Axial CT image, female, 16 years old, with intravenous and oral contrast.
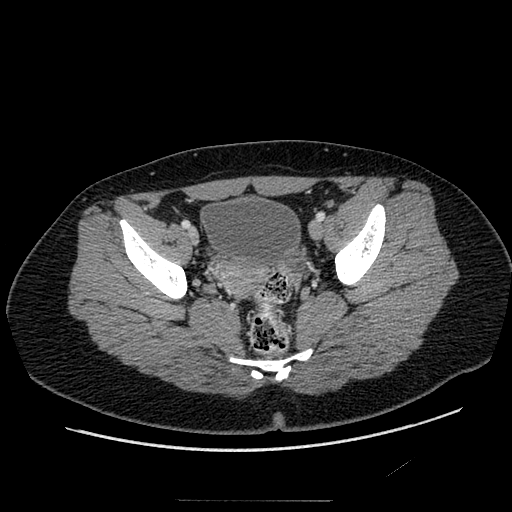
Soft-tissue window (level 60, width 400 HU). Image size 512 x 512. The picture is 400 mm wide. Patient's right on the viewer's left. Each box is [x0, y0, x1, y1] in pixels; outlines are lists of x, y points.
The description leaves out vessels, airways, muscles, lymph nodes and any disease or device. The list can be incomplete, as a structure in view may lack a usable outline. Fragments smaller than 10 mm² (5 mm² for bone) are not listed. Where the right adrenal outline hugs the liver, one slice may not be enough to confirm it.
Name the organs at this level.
Large bowel, bladder, rectum, uterus with cervix and gonad.
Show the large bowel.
At [255, 268, 292, 305].
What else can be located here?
- Bladder: outline 242,197 272,200 294,213 299,222 300,236 298,244 288,256 265,263 228,257 212,247 200,219 202,207
- Rectum: [250, 304, 289, 356]
- Uterus with cervix: [217, 259, 267, 297]
- Gonad: [287, 251, 305, 279]
- Bone: outline 123,219 157,254 181,267 185,274 187,286 185,293 181,297 171,297 160,291 132,263 125,250 123,232 120,225 120,221; outline 309,349 311,349 312,351 307,359 300,360 293,358 282,366 283,368 289,366 291,369 288,372 288,375 280,380 275,378 278,372 277,371 266,370 257,365 247,365 244,363 230,361 231,357 242,360 254,361 284,360; [251, 370, 262, 379]; outline 377,204 383,207 385,214 384,235 381,247 367,271 355,283 346,284 337,276 335,257 362,229 370,212
- Body surface (skin): outline 266,140 312,140 385,152 414,162 463,191 487,218 511,257 509,296 487,360 480,367 451,379 428,396 368,421 309,433 271,431 250,437 189,435 144,427 107,417 41,387 30,375 14,338 8,318 8,295 22,263 64,209 92,184 159,158 195,148